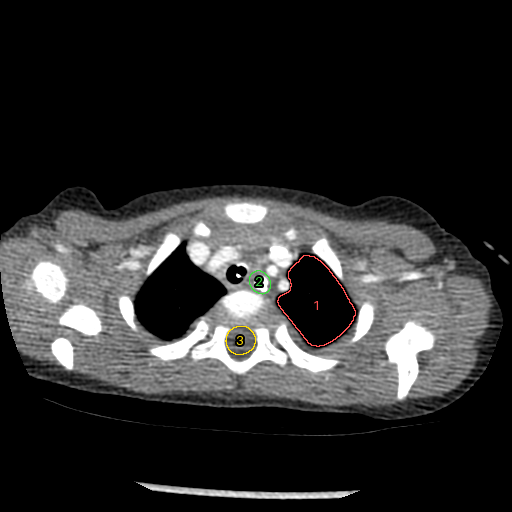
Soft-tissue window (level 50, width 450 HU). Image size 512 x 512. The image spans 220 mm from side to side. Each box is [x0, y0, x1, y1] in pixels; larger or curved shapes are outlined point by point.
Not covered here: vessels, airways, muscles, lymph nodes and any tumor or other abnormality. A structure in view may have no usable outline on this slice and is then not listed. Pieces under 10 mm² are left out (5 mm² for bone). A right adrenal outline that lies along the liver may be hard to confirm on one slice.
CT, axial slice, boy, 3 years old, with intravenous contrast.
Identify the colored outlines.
1: left lung
2: esophagus
3: spinal canal
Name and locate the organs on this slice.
[{"structure": "spinal canal", "location": ["outline 236,326 248,327 255,336 255,343 253,348 243,354 235,354 231,352 226,345 225,340 228,331"]},
{"structure": "right lung", "location": ["outline 181,246 189,261 216,280 225,291 196,316 182,333 166,339 151,331 140,320 136,311 136,300 148,279"], "area": "8.6 cm²"},
{"structure": "left lung", "location": ["outline 303,255 314,256 329,269 355,310 349,326 324,345 308,343 277,302 278,297 290,289 288,271"], "area": "8.4 cm²"},
{"structure": "esophagus", "location": ["[249, 270, 270, 294]"]},
{"structure": "bones", "location": ["outline 40,262 49,262 58,266 66,279 63,295 55,302 49,300 39,291 37,291 37,288 32,279 33,271", "[51, 338, 73, 369]", "outline 80,304 91,309 100,321 101,329 94,335 85,334 75,328 61,324 59,322 59,319 65,312 72,306", "[119, 296, 135, 329]", "[147, 234, 179, 273]", "outline 202,320 208,327 207,332 203,338 199,339 194,343 183,356 174,359 164,360 151,352 153,348 172,344 187,337 196,328 198,323", "outline 218,326 228,328 224,338 224,345 228,355 234,361 242,362 255,351 257,347 257,335 255,330 258,328 265,328 268,331 269,341 286,355 285,363 282,365 270,359 262,360 244,372 239,373 230,369 217,358 203,357 195,359 192,357 192,351 197,346 210,341", "[195, 223, 209, 236]", "outline 241,290 259,295 263,302 254,313 251,313 248,316 244,317 237,317 229,312 222,301 226,296", "outline 243,203 262,206 266,209 266,212 259,221 252,223 238,222 227,215 225,208 229,204", "outline 282,324 285,325 287,333 291,340 302,351 313,356 335,360 336,363 328,369 317,372 310,371 306,368 300,367 293,363 287,350 277,340 275,335 278,327", "[286, 229, 294, 238]", "[312, 238, 341, 277]", "[352, 303, 373, 341]", "outline 410,321 428,331 433,336 433,342 429,349 423,349 416,353 415,358 418,365 416,378 407,393 399,398 397,364 389,360 386,351 386,343"]},
{"structure": "skin surface", "location": ["outline 216,184 278,186 343,202 397,197 426,211 481,262 497,300 500,311 498,334 487,363 475,382 456,400 432,413 408,419 379,420 341,413 146,401 81,391 35,375 20,354 1,305 4,301 0,282 1,231 71,189 85,190 106,203 119,204 155,191"]}]